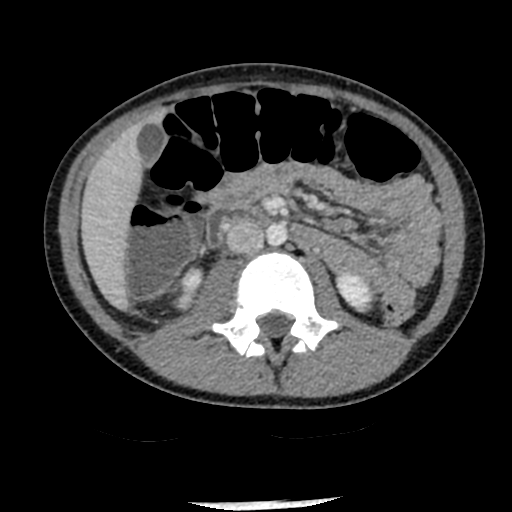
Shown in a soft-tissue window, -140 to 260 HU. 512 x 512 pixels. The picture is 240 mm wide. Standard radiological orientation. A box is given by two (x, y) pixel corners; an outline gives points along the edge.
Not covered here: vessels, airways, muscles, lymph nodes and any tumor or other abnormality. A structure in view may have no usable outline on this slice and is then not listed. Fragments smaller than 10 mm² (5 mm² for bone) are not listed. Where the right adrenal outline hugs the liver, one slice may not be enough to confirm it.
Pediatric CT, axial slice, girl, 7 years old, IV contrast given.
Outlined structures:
- Liver: outline (162, 106) (158, 120) (142, 122) (133, 138) (141, 175) (129, 205) (124, 234) (122, 279) (128, 310) (123, 312) (105, 299) (88, 267) (81, 235) (82, 196) (88, 175) (104, 151) (133, 124); about 15.7 cm² on this slice
- Large intestine: outline (262, 86) (315, 94) (334, 101) (348, 113) (360, 110) (380, 116) (415, 140) (423, 152) (422, 163) (415, 171) (384, 183) (365, 181) (328, 165) (288, 160) (275, 164) (259, 163) (244, 173) (225, 173) (213, 189) (198, 196) (208, 207) (203, 215) (197, 255) (174, 277) (161, 296) (146, 302) (132, 300) (125, 288) (128, 222) (144, 172) (159, 158) (167, 142) (161, 123) (162, 114) (186, 97) (238, 88) (255, 90); (379, 301)-(415, 327); about 60.2 cm² on this slice
- Gallbladder: (135, 121)-(165, 166); about 2.3 cm² on this slice
- Right kidney: outline (191, 266) (200, 266) (204, 271) (205, 276) (195, 292) (189, 309) (185, 312) (181, 312) (176, 307) (175, 299) (180, 291) (184, 273); about 1.8 cm² on this slice
- Small intestine: outline (286, 162) (328, 167) (371, 185) (389, 184) (415, 172) (423, 174) (433, 184) (432, 200) (443, 221) (442, 253) (435, 275) (426, 287) (417, 291) (413, 306) (386, 299) (377, 301) (360, 272) (343, 269) (333, 273) (313, 253) (288, 237) (294, 222) (336, 236) (378, 257) (386, 240) (386, 218) (373, 217) (336, 203) (297, 180) (284, 195) (270, 193) (245, 204) (207, 202) (200, 197) (214, 190) (226, 174) (240, 175) (260, 165); about 31.7 cm² on this slice
- Duodenum: outline (212, 205) (251, 206) (266, 213) (270, 218) (270, 223) (265, 227) (262, 227) (252, 221) (235, 221) (227, 223) (223, 227) (220, 246) (215, 249) (209, 249) (206, 242) (205, 220) (206, 214); about 3.3 cm² on this slice
- Left kidney: (336, 271)-(374, 315); about 2.6 cm² on this slice
- Skeleton: outline (275, 252) (288, 255) (299, 263) (311, 284) (315, 310) (320, 317) (334, 321) (337, 326) (329, 330) (312, 350) (306, 345) (304, 351) (296, 352) (293, 348) (301, 339) (290, 332) (296, 319) (292, 314) (273, 308) (255, 319) (259, 332) (253, 341) (262, 346) (263, 353) (247, 356) (212, 326) (215, 323) (224, 324) (235, 315) (239, 306) (239, 282) (247, 265) (258, 256)
- Outer skin contour: outline (256, 62) (304, 66) (338, 74) (389, 96) (418, 116) (450, 146) (466, 168) (477, 192) (483, 219) (484, 257) (479, 286) (469, 310) (452, 337) (425, 366) (395, 387) (363, 401) (320, 409) (265, 409) (216, 405) (173, 395) (134, 377) (106, 357) (70, 317) (50, 278) (44, 250) (45, 203) (56, 169) (75, 140) (107, 112) (159, 83) (205, 68)